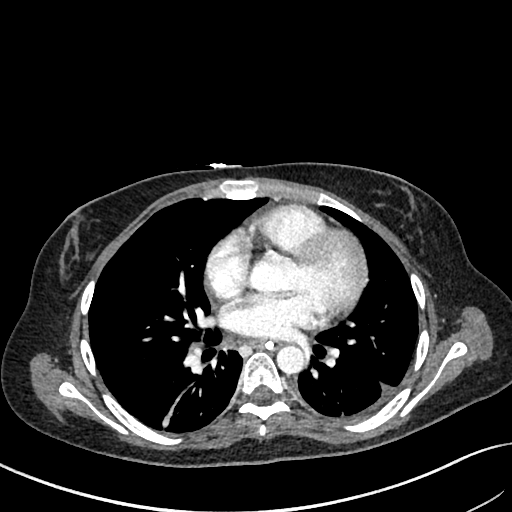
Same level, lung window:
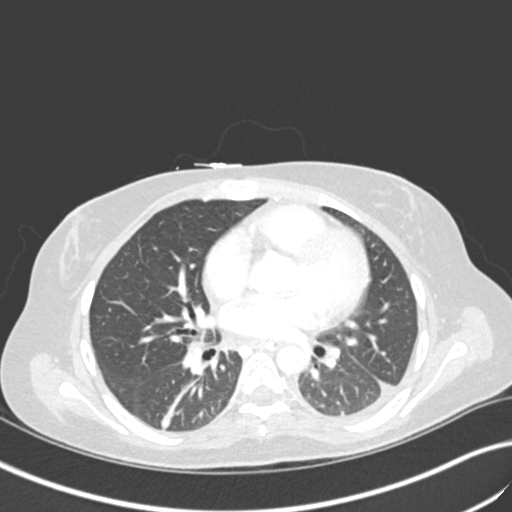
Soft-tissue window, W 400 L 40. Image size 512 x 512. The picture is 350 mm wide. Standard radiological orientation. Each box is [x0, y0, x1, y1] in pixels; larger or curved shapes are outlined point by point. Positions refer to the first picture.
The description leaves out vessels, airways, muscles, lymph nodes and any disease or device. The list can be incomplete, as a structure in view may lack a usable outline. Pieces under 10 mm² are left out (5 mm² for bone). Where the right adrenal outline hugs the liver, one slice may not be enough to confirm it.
Axial CT, 15-year-old girl, contrast given.
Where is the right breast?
Outline 86,204 91,206 99,217 101,224 100,246 86,271 72,286 67,288 60,283 55,268 62,229 67,217 73,211; 12.6 cm².
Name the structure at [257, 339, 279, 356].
Esophagus.
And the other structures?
- Right lung: outline 189,198 263,198 265,202 209,252 203,284 210,311 207,315 200,310 196,313 197,323 202,328 219,330 219,347 222,350 234,350 240,355 242,366 235,390 226,407 211,422 197,430 178,433 146,425 129,413 106,387 90,345 88,311 98,277 118,248 152,214 with a hole 194,343 202,348 202,370 198,374 183,362; 119.0 cm²
- Heart: outline 276,201 305,204 349,230 365,254 367,280 349,314 321,331 281,339 240,335 223,327 214,315 204,283 206,263 212,249 223,237 257,210; 81.4 cm²
- Spinal canal: [251, 385, 275, 405]
- Left lung: outline 323,207 334,208 361,222 390,246 408,274 418,307 418,337 405,375 397,385 385,388 367,408 351,415 324,415 311,407 298,389 298,376 309,363 315,337 349,314 368,281 366,259 359,241 323,212 with a hole 330,348 338,351 331,366 325,362; 60.7 cm²
- Left breast: outline 390,180 411,188 424,198 427,203 431,215 431,224 424,238 418,237 401,222 375,206 369,200 369,196 380,183; 9.9 cm²
- Bones: outline 64,382 69,382 96,410 108,419 121,426 126,430 127,433 122,433 107,423 84,401 76,397 62,395 59,392 59,387; outline 82,340 85,340 87,342 93,356 95,374 92,374 90,372 83,360 80,349 80,344; outline 92,281 94,285 91,300 87,311 83,313 81,311 81,299 84,290; outline 105,395 109,396 129,415 153,432 166,438 173,440 178,439 180,441 177,443 162,444 151,441 134,433 123,424 106,405 103,397; [220, 180, 257, 199]; outline 277,401 282,401 288,407 289,410 277,411 270,414 265,419 262,419 258,415 248,411 241,412 239,410 246,403 251,403 256,406 270,406; [242, 352, 282, 393]; [259, 426, 265, 435]; outline 320,194 323,194 350,209 359,217 359,219 330,205 322,203 319,204 318,200; outline 406,389 409,389 409,393 406,400 401,407 383,423 372,429 362,432 352,431 346,428 346,426 357,425 374,416 400,392; outline 456,342 461,342 464,344 467,349 466,352 460,356 450,359 444,365 439,375 429,389 410,410 402,416 400,414 403,409 434,379 442,362 451,347; outline 412,275 415,275 418,278 423,287 425,298 423,307 420,306 412,287; [415, 331, 428, 369]
- Skin surface: outline 290,162 344,164 391,174 421,189 444,208 459,233 469,260 510,296 510,386 433,425 373,449 336,457 317,456 224,467 163,467 101,455 46,435 15,413 1,392 1,353 28,300 38,255 67,216 91,200 161,174 218,164 263,166